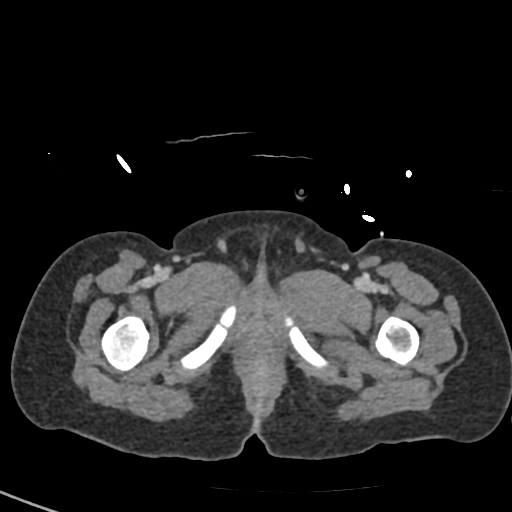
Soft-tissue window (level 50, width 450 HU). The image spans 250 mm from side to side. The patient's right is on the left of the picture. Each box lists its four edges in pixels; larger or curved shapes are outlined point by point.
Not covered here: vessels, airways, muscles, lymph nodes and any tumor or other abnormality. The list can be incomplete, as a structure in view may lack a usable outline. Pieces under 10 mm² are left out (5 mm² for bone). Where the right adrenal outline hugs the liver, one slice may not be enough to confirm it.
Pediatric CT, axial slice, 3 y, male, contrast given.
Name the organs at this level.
Rectum, upper right femur and upper left femur.
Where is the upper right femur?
Outline (128, 317) (138, 318) (143, 323) (148, 333) (148, 340) (147, 349) (143, 356) (132, 367) (123, 370) (117, 368) (108, 360) (102, 347) (102, 338) (112, 325); area 4.4 cm².
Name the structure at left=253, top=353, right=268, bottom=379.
Rectum.
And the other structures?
- Upper left femur: outline (390, 317) (403, 320) (413, 327) (417, 333) (418, 343) (416, 351) (414, 355) (405, 363) (400, 363) (388, 357) (384, 357) (378, 351) (375, 345) (382, 325); area 3.6 cm²
- Remaining bones: outline (231, 307) (235, 310) (234, 317) (232, 322) (226, 328) (225, 337) (221, 343) (212, 354) (197, 367) (188, 368) (184, 366) (182, 363) (183, 358) (199, 347) (209, 337) (215, 327) (220, 322) (225, 311); outline (293, 328) (296, 328) (301, 333) (310, 347) (324, 360) (324, 363) (322, 365) (317, 366) (312, 364) (305, 359) (296, 349) (290, 337) (290, 331)
- Body surface (skin): outline (238, 210) (296, 212) (344, 240) (352, 251) (378, 238) (397, 238) (436, 248) (458, 260) (484, 287) (510, 330) (510, 413) (494, 429) (473, 441) (437, 438) (379, 445) (345, 457) (292, 459) (270, 452) (252, 435) (240, 451) (215, 461) (132, 455) (66, 431) (41, 427) (24, 414) (14, 395) (10, 376) (14, 343) (38, 283) (65, 250) (85, 238) (106, 232) (133, 232) (167, 249) (174, 237) (190, 224)